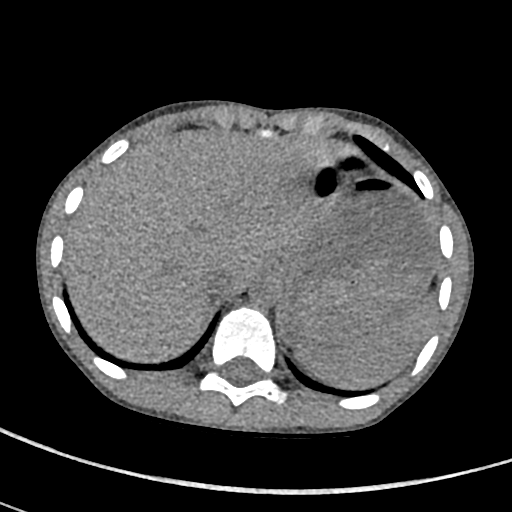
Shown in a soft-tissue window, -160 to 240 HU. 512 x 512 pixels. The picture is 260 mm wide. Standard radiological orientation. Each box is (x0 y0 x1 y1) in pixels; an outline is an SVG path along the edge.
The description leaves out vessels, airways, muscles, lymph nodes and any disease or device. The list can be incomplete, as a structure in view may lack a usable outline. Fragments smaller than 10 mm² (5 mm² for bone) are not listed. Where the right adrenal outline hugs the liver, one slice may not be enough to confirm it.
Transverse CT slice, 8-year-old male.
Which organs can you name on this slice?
Liver, right lung, vertebral canal, stomach, left lung, spleen and large bowel.
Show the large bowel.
Outline M351 153H357L363 156L377 169V171L362 173L351 177L325 205H322L310 194L308 188L312 174L320 165Z; area 4.6 cm².
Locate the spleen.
Outline M434 292L435 315L418 352L403 370L381 383L364 387L331 385L305 370L294 355L297 350L329 348L369 336L413 314Z; area 15.0 cm².
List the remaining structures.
- Liver: outline M186 130L230 131L265 138L329 137L348 143L351 151L320 163L311 172L306 190L321 208L284 275L257 279L224 301L200 337L175 357L155 363L122 359L100 346L87 333L74 311L65 280L68 233L86 190L103 170L148 140Z; area 111.3 cm²
- Right lung: outline M72 313L74 314L83 331L99 348L122 362L136 365H159L178 358L187 352L205 334L214 319V325L203 346L192 359L181 367L173 369L134 368L129 366H122L101 357L82 338L74 321Z; area 2.8 cm²
- Vertebral canal: (225 357 257 386)
- Stomach: outline M368 174L385 175L400 182L417 196L431 216L436 233L437 263L425 293L408 313L372 331L331 344L289 348L280 334V308L290 268L329 203L350 180Z; area 50.3 cm²
- Left lung: outline M290 365H293L305 376L324 386L335 390L350 393H328L325 391H320L308 387L295 376L290 368Z; outline M355 136H360L368 140L396 161L411 175L417 189L414 190L378 165L355 142Z; area 3.5 cm²
- Bone: (51 236 62 266); (53 297 70 331); (65 187 82 213); (94 358 125 378); (102 140 127 163); outline M210 373L215 374L237 388H243L262 380H269L274 384L277 389L283 392L285 395L281 402L269 399L264 395H252L241 403L235 405L225 393L212 389L204 390L200 387L202 380Z; outline M242 308L260 313L269 325L274 346V357L271 368L268 371L243 354L236 355L220 364L214 361L213 347L221 322L231 312Z; (340 395 378 409); outline M434 336L437 337V343L430 358L418 372L412 374L416 366L418 356L424 346Z; (414 171 433 198); (439 226 452 257); (439 278 451 309)
- Body surface (skin): outline M196 100H224L275 109L341 108L368 114L394 128L415 147L456 204L473 249V279L463 319L449 349L430 377L378 422L353 431L294 438L159 419L128 409L105 396L73 362L52 333L42 308L36 275L38 229L52 193L85 156L128 122L165 105Z